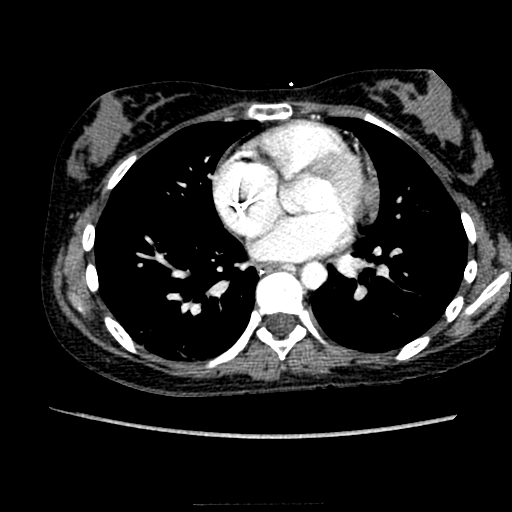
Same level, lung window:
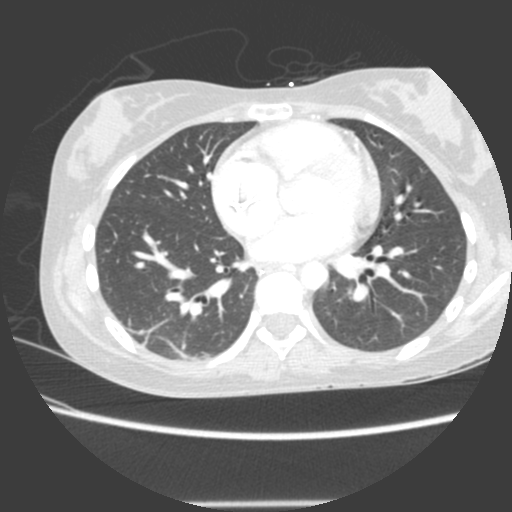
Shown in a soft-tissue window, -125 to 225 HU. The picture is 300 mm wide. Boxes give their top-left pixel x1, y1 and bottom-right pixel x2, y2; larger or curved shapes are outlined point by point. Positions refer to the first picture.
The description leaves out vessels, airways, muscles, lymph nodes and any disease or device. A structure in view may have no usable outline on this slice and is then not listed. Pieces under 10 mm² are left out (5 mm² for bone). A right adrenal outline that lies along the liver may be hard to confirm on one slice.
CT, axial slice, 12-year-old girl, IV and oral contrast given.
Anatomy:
Right breast: outline [170, 81, 221, 87, 230, 97, 220, 107, 181, 119, 128, 151, 105, 173, 97, 191, 85, 203, 73, 205, 64, 201, 53, 184, 58, 155, 66, 136, 89, 107, 101, 96, 120, 88]
Right lung: outline [249, 121, 255, 124, 223, 150, 213, 170, 205, 175, 211, 183, 211, 200, 221, 225, 243, 248, 243, 257, 237, 257, 231, 266, 241, 272, 252, 268, 257, 276, 249, 318, 239, 336, 215, 355, 190, 355, 183, 351, 184, 343, 178, 348, 170, 342, 177, 356, 174, 359, 165, 357, 146, 346, 147, 336, 138, 342, 132, 336, 134, 331, 119, 320, 104, 300, 96, 265, 96, 228, 112, 191, 130, 168, 172, 135, 206, 122] with a hole [203, 150, 212, 155, 206, 164, 203, 162] with a hole [174, 179, 184, 181, 188, 186, 181, 188] with a hole [145, 232, 160, 242, 157, 247, 168, 253, 170, 262, 183, 269, 188, 267, 193, 275, 182, 281, 171, 278, 167, 269, 151, 260, 145, 260, 144, 266, 137, 268, 135, 264, 140, 260, 133, 253, 151, 252, 151, 247, 143, 239] with a hole [222, 278, 229, 278, 231, 283, 222, 296, 224, 310, 220, 316, 217, 299, 208, 300, 201, 293] with a hole [168, 289, 179, 291, 186, 299, 194, 295, 194, 299, 203, 304, 202, 312, 194, 319, 188, 313, 182, 315, 179, 304, 165, 298]
Heart: outline [291, 119, 335, 126, 360, 143, 377, 176, 378, 207, 359, 235, 335, 253, 295, 263, 259, 261, 250, 255, 244, 239, 233, 234, 219, 216, 213, 197, 214, 173, 221, 158, 238, 140, 264, 126]
Esophagus: x1=257 y1=264 x2=274 y2=276
Spinal canal: x1=266 y1=313 x2=293 y2=336
Left lung: outline [334, 118, 355, 118, 367, 122, 408, 146, 441, 183, 459, 213, 465, 233, 467, 244, 463, 273, 443, 311, 422, 333, 402, 345, 383, 351, 364, 351, 339, 343, 324, 330, 312, 308, 314, 293, 328, 284, 331, 269, 355, 282, 347, 292, 356, 302, 368, 295, 368, 286, 358, 280, 366, 269, 372, 270, 374, 278, 384, 278, 399, 290, 422, 298, 418, 291, 397, 283, 385, 262, 368, 260, 356, 254, 374, 230, 380, 215, 380, 179, 370, 153, 360, 139, 350, 129, 333, 123, 331, 120] with a hole [400, 194, 404, 200, 397, 204, 394, 198] with a hole [375, 245, 382, 247, 383, 254, 374, 259, 371, 249] with a hole [396, 245, 404, 252, 389, 258, 386, 254]
Left breast: outline [376, 70, 430, 70, 439, 76, 468, 114, 491, 156, 503, 198, 499, 207, 481, 207, 429, 147, 389, 118, 362, 105, 331, 102, 314, 94, 314, 87, 327, 80]
Bones: x1=82 y1=225 x2=94 y2=250; x1=86 y1=265 x2=97 y2=290; outline [107, 318, 115, 321, 128, 335, 133, 346, 133, 351, 130, 351, 125, 348, 114, 337, 106, 325, 105, 321]; outline [132, 156, 135, 157, 134, 161, 120, 179, 112, 187, 108, 187, 108, 182, 115, 171, 119, 166]; outline [254, 311, 258, 313, 260, 319, 252, 330, 245, 345, 232, 358, 212, 365, 211, 363, 215, 359, 229, 350, 242, 336, 250, 322, 252, 313]; x1=249 y1=103 x2=291 y2=120; outline [277, 272, 286, 272, 290, 274, 301, 286, 302, 293, 300, 303, 302, 309, 308, 313, 317, 336, 308, 329, 296, 313, 281, 311, 272, 313, 260, 312, 261, 307, 257, 301, 257, 293, 262, 285, 263, 279, 270, 274]; outline [298, 325, 305, 329, 305, 334, 288, 350, 283, 359, 280, 359, 277, 352, 260, 339, 257, 334, 257, 331, 259, 329, 265, 328, 271, 334, 274, 340, 282, 341, 286, 340]; outline [367, 114, 373, 116, 391, 128, 395, 133, 376, 123, 365, 119]; outline [424, 337, 426, 337, 428, 341, 423, 348, 408, 358, 398, 359, 397, 357, 407, 344, 414, 340]; x1=446 y1=297 x2=463 y2=321; x1=462 y1=213 x2=476 y2=242; x1=464 y1=261 x2=476 y2=281; outline [506, 272, 507, 277, 499, 289, 482, 302, 471, 313, 467, 313, 466, 309, 481, 295, 484, 290]
Skin surface: outline [373, 68, 434, 70, 473, 121, 495, 167, 510, 211, 510, 301, 497, 338, 483, 356, 441, 375, 391, 385, 176, 397, 141, 391, 113, 381, 81, 365, 68, 353, 52, 332, 42, 303, 42, 242, 56, 155, 72, 125, 99, 96, 117, 88, 162, 80, 203, 82, 232, 89, 280, 89]